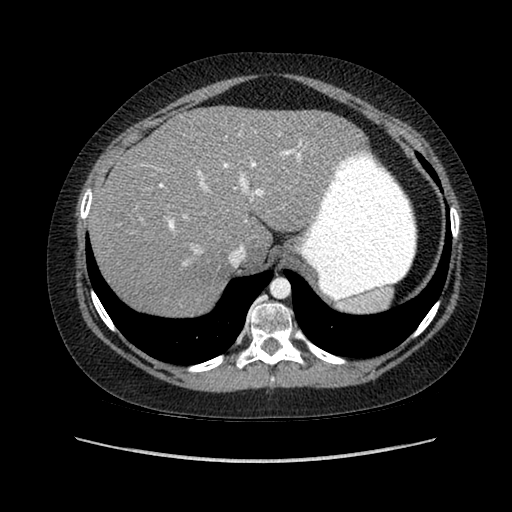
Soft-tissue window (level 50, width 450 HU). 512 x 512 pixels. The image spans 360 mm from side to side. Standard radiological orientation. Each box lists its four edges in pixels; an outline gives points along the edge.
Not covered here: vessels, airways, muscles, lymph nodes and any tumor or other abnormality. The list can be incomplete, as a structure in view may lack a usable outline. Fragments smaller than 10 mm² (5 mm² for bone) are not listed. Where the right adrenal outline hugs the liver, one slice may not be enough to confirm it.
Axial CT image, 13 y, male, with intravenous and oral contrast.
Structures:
The spinal canal is at left=261, top=338, right=281, bottom=354. Right lung at outline (88, 247) (101, 277) (117, 298) (135, 312) (157, 318) (185, 320) (205, 316) (216, 307) (226, 287) (235, 278) (263, 272) (270, 272) (271, 278) (251, 302) (243, 326) (223, 352) (198, 363) (171, 363) (137, 347) (114, 324) (92, 286) (86, 262); 35.8 cm². Left lung: outline (448, 233) (451, 249) (439, 296) (417, 326) (393, 348) (367, 357) (337, 355) (319, 347) (302, 330) (294, 312) (292, 284) (286, 271) (302, 278) (315, 295) (335, 312) (350, 316) (380, 314) (415, 298) (428, 285) (440, 263); left=424, top=163, right=434, bottom=175; 32.2 cm². Esophagus: left=272, top=253, right=284, bottom=269. Liver at outline (216, 105) (268, 110) (326, 110) (352, 122) (364, 133) (366, 140) (364, 145) (347, 149) (333, 161) (305, 223) (295, 231) (270, 229) (273, 241) (264, 262) (232, 275) (210, 309) (190, 317) (136, 311) (113, 291) (96, 261) (89, 235) (94, 205) (110, 172) (128, 149) (170, 118) (194, 108); 186.2 cm². Spleen at left=332, top=286, right=394, bottom=314; 5.5 cm². The stomach is at outline (361, 148) (371, 151) (381, 161) (411, 202) (417, 224) (416, 250) (409, 270) (400, 281) (332, 300) (319, 288) (315, 272) (299, 258) (282, 251) (282, 246) (308, 224) (337, 161); 64.0 cm². Bones at left=80, top=192, right=91, bottom=217; outline (93, 294) (97, 297) (109, 317) (113, 325) (111, 328) (105, 323) (96, 309) (92, 300); outline (217, 357) (221, 358) (221, 362) (211, 369) (204, 371) (193, 371) (191, 369) (195, 365); outline (263, 304) (279, 304) (287, 310) (291, 326) (288, 339) (299, 353) (300, 362) (282, 359) (268, 363) (260, 359) (255, 359) (241, 367) (237, 365) (238, 359) (249, 348) (253, 339) (252, 330) (248, 324) (249, 312) (254, 306) with a hole (269, 336) (278, 340) (282, 346) (272, 356) (260, 348) (263, 341); outline (311, 345) (316, 346) (321, 350) (340, 358) (341, 362) (329, 363) (324, 361) (312, 351) (310, 348); outline (435, 304) (438, 305) (435, 314) (427, 325) (417, 334) (416, 331) (418, 327); left=450, top=209, right=458, bottom=234. Skin surface: outline (232, 52) (318, 54) (372, 70) (413, 97) (441, 129) (458, 155) (483, 214) (487, 240) (485, 284) (477, 319) (463, 351) (455, 363) (423, 391) (382, 407) (323, 419) (218, 421) (177, 417) (117, 399) (99, 387) (69, 353) (50, 304) (46, 250) (56, 201) (72, 164) (90, 137) (148, 83) (188, 62).